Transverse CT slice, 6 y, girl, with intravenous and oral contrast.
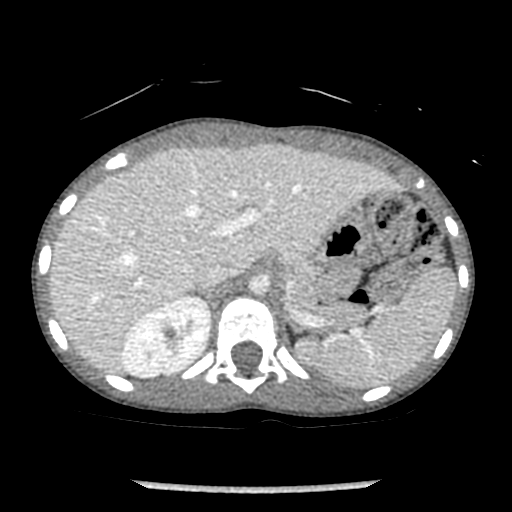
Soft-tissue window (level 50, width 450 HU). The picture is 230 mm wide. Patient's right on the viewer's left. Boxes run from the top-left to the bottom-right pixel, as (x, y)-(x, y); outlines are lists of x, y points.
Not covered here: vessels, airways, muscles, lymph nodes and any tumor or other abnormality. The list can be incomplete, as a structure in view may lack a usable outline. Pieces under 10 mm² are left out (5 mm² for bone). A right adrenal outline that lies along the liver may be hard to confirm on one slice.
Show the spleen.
Outline (441, 268) (450, 269) (454, 274) (454, 294) (447, 325) (433, 349) (398, 379) (377, 387) (348, 389) (328, 380) (297, 356) (294, 345) (303, 336) (326, 339) (334, 333) (351, 334) (367, 330) (376, 319) (399, 303) (417, 277).
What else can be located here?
Vertebral canal: (232, 341)-(261, 369)
Liver: outline (274, 142) (362, 162) (393, 178) (404, 189) (374, 193) (355, 203) (304, 257) (285, 261) (275, 252) (265, 251) (228, 279) (192, 289) (159, 305) (140, 318) (125, 335) (123, 372) (107, 371) (87, 360) (58, 322) (51, 295) (54, 249) (60, 230) (72, 211) (107, 179) (150, 156) (189, 150) (242, 150)
Stomach: outline (356, 206) (362, 207) (365, 211) (368, 251) (356, 286) (349, 293) (343, 294) (331, 283) (314, 255) (328, 235)
Large bowel: outline (382, 193) (409, 194) (433, 212) (445, 231) (446, 259) (443, 264) (414, 279) (390, 303) (356, 302) (352, 293) (370, 274) (372, 259) (365, 203)
Right kidney: outline (181, 297) (198, 297) (209, 309) (210, 333) (204, 350) (191, 366) (183, 370) (153, 377) (133, 375) (124, 360) (125, 342) (130, 330) (150, 312)
Bone: (38, 246)-(52, 273); (49, 320)-(67, 349); (59, 194)-(76, 214); (106, 153)-(127, 169); (106, 375)-(132, 391); (182, 352)-(213, 378); outline (237, 298) (251, 299) (267, 309) (274, 321) (272, 336) (276, 346) (272, 352) (273, 356) (276, 356) (281, 347) (284, 348) (307, 377) (294, 375) (277, 358) (276, 361) (285, 372) (286, 379) (279, 382) (278, 375) (274, 371) (261, 372) (258, 366) (263, 350) (252, 339) (246, 339) (234, 344) (230, 350) (236, 368) (233, 375) (247, 380) (264, 376) (265, 379) (260, 384) (248, 393) (225, 373) (219, 373) (215, 383) (205, 379) (208, 371) (216, 363) (221, 314) (224, 308); (363, 386)-(390, 401); (418, 181)-(422, 187); (434, 329)-(452, 358); (445, 216)-(458, 236); (458, 265)-(468, 287)
Body surface (skin): outline (203, 117) (229, 118) (268, 126) (327, 126) (357, 132) (395, 149) (435, 182) (466, 231) (473, 257) (474, 283) (469, 312) (459, 339) (442, 367) (424, 385) (383, 409) (347, 417) (296, 417) (254, 410) (171, 414) (111, 401) (88, 388) (62, 365) (42, 333) (32, 296) (32, 259) (48, 212) (68, 184) (112, 148) (159, 126)